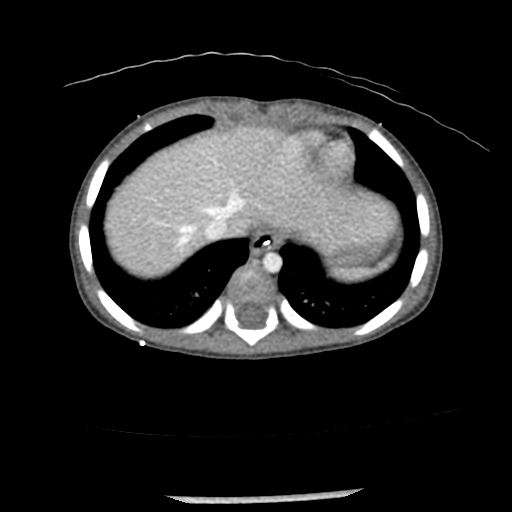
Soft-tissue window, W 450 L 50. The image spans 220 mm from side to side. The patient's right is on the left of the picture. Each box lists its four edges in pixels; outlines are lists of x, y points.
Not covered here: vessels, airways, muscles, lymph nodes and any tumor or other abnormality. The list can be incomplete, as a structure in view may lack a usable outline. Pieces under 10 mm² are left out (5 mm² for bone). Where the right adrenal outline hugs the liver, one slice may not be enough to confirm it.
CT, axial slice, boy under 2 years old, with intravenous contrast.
Outlined structures:
Right lung: outline (187, 117) (201, 117) (209, 124) (154, 149) (111, 188) (100, 220) (107, 255) (127, 277) (152, 285) (168, 279) (199, 252) (220, 242) (243, 240) (247, 254) (216, 297) (194, 317) (180, 323) (149, 323) (126, 311) (102, 284) (92, 252) (92, 216) (113, 163) (142, 136)
Liver: outline (240, 126) (282, 130) (285, 136) (278, 152) (281, 169) (295, 187) (310, 196) (330, 198) (345, 187) (382, 196) (395, 208) (399, 217) (391, 239) (381, 245) (325, 256) (290, 231) (256, 225) (244, 233) (205, 243) (157, 275) (140, 276) (122, 266) (110, 249) (104, 216) (113, 194) (123, 181) (158, 154) (196, 138)
Spinal canal: left=236, top=299, right=267, bottom=327
Esophagus: left=250, top=228, right=280, bottom=256
Left lung: outline (359, 133) (395, 163) (411, 188) (417, 217) (417, 251) (407, 283) (393, 301) (364, 321) (329, 326) (301, 315) (280, 290) (282, 248) (294, 244) (309, 250) (316, 256) (327, 280) (341, 286) (356, 286) (389, 271) (398, 261) (405, 240) (404, 222) (396, 203) (357, 178) (354, 136)
Heart: outline (313, 126) (325, 126) (343, 133) (353, 147) (353, 162) (346, 179) (335, 192) (325, 196) (300, 188) (287, 173) (281, 159) (284, 142) (299, 130)
Stomach: outline (386, 244) (388, 245) (388, 247) (385, 252) (373, 263) (347, 265) (326, 265) (324, 263) (324, 259) (327, 257) (356, 250) (380, 247)
Spleen: outline (393, 252) (395, 253) (395, 257) (387, 267) (378, 273) (362, 279) (354, 281) (341, 281) (332, 277) (328, 273) (328, 269) (334, 266) (373, 266)
Skeleton: left=79, top=226, right=91, bottom=270; left=86, top=161, right=107, bottom=206; outline (99, 291) (105, 293) (132, 320) (138, 330) (133, 330) (117, 320) (101, 302) (98, 295); left=145, top=125, right=153, bottom=130; left=184, top=300, right=221, bottom=333; outline (228, 304) (230, 304) (233, 308) (233, 313) (238, 323) (237, 325) (241, 329) (263, 329) (266, 326) (269, 310) (271, 308) (275, 311) (277, 323) (272, 330) (258, 339) (253, 344) (250, 344) (227, 326) (225, 317); left=281, top=300, right=312, bottom=328; outline (397, 301) (400, 301) (401, 304) (398, 310) (388, 320) (366, 333) (356, 333) (369, 321); outline (373, 130) (376, 130) (396, 151) (401, 159) (401, 165) (396, 162) (376, 142) (370, 138) (369, 135); left=411, top=250, right=427, bottom=285; left=417, top=195, right=429, bottom=234
Outer skin contour: outline (212, 96) (239, 96) (263, 101) (301, 98) (324, 102) (376, 124) (401, 145) (431, 191) (441, 228) (441, 261) (435, 286) (425, 306) (414, 317) (361, 343) (271, 359) (216, 359) (160, 349) (131, 339) (98, 319) (82, 298) (70, 251) (74, 208) (86, 177) (106, 149) (143, 116) (167, 106)